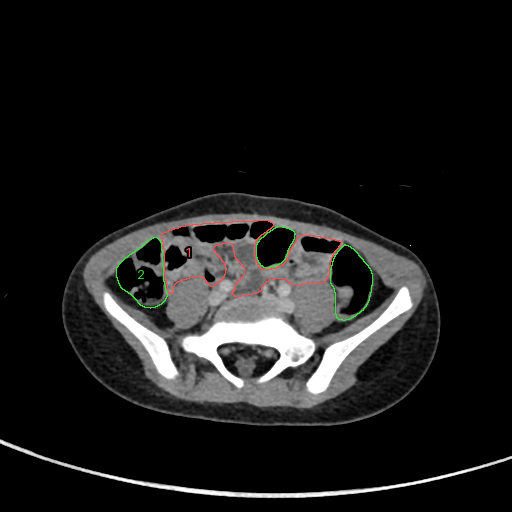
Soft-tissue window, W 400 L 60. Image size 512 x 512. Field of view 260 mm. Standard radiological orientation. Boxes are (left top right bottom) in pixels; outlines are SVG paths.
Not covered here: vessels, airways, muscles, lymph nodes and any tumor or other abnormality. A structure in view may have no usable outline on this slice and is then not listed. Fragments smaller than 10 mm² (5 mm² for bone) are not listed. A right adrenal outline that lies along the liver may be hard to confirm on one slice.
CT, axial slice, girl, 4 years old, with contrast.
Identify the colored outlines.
1: small bowel
2: large bowel
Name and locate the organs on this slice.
Large bowel: outline M153 237H157L161 242L163 280L167 296L161 304L150 308L140 305L129 293L120 287L116 277V267L125 257Z; (256 226 295 268); (330 244 372 320)
Small bowel: outline M254 220L273 223L254 245L255 259L263 269L281 265L300 235L341 241L331 258L326 280L291 284L284 278H275L267 281L256 293L234 296L231 293L244 268L235 258L232 245L223 243L213 248L226 268L219 282L210 286L201 276H194L178 281L173 292H168L163 232L192 224Z
Bone: outline M105 294H108L131 318L160 337L165 342L169 357L177 372L173 377L167 378L158 371L149 352L142 342L107 310L104 303Z; outline M271 317L279 318L300 336L310 340L313 343V351L302 363L289 365L265 381L259 380L273 367L281 355L275 347L260 343L231 341L221 343L216 348L224 367L242 381L243 384L238 387L226 378L210 360L193 351H188L183 345L185 338L202 336L218 322L254 323Z; outline M403 287L408 291L411 306L371 333L352 349L337 367L323 391L318 393L311 392L308 389L307 383L318 369L326 350L331 345L354 336L373 323L388 308Z
Body surface (skin): outline M225 192L290 198L329 208L400 244L420 259L435 288L440 327L433 360L410 393L388 409L348 424L306 427L247 425L149 410L114 394L89 373L68 341L62 317L66 283L81 256L100 239L120 228L183 202Z